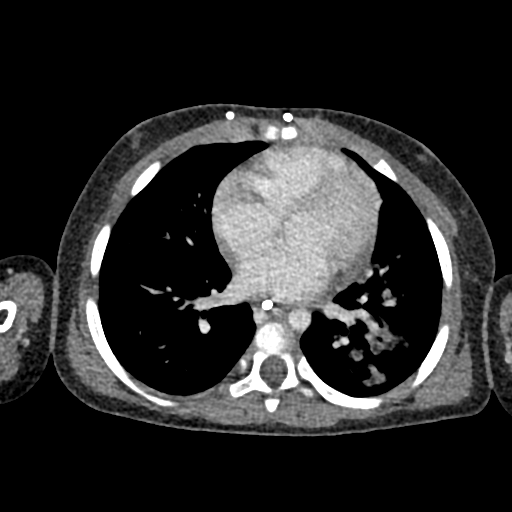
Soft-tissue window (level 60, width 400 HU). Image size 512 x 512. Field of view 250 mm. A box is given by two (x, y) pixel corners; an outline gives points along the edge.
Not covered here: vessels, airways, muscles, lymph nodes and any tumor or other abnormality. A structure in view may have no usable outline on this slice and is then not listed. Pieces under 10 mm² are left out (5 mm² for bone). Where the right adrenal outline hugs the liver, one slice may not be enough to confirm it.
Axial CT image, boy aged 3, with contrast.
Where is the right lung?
Outline (241, 142) (262, 142) (264, 147) (234, 165) (215, 186) (209, 211) (203, 208) (203, 213) (209, 217) (217, 250) (229, 270) (229, 280) (221, 290) (212, 287) (206, 295) (198, 294) (189, 299) (174, 294) (170, 298) (173, 302) (182, 301) (177, 310) (190, 308) (196, 312) (200, 334) (205, 335) (212, 329) (208, 317) (203, 314) (221, 306) (246, 304) (255, 328) (243, 352) (217, 382) (192, 393) (168, 393) (132, 374) (120, 362) (106, 338) (100, 316) (100, 270) (106, 247) (126, 207) (173, 160) (195, 146) with a hole (141, 283) (156, 289) (168, 285) (174, 292) (154, 296) (141, 288).
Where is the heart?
Outline (291, 143) (316, 144) (345, 156) (369, 178) (378, 196) (373, 249) (363, 270) (330, 295) (301, 300) (264, 293) (243, 281) (222, 254) (213, 225) (214, 198) (222, 181) (256, 154).
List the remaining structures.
Spinal canal: (260, 356)-(286, 383)
Left lung: outline (353, 155) (398, 185) (410, 198) (425, 222) (441, 272) (439, 319) (427, 353) (402, 381) (386, 391) (365, 396) (349, 395) (329, 385) (316, 373) (300, 346) (300, 339) (311, 325) (315, 313) (337, 320) (348, 329) (363, 323) (363, 338) (374, 355) (408, 344) (383, 319) (364, 307) (368, 301) (366, 292) (356, 299) (359, 306) (353, 309) (334, 299) (352, 284) (361, 285) (370, 278) (382, 277) (389, 268) (372, 258) (383, 200) (375, 181) with a hole (387, 287) (397, 298) (392, 307) (384, 307) (380, 303) (380, 293) with a hole (338, 334) (347, 335) (364, 350) (361, 361) (354, 362) (346, 349) (331, 346) with a hole (370, 363) (386, 378) (382, 383) (369, 387) (363, 380) (368, 376) (367, 365)
Esophagus: (252, 294)-(287, 316)
Bones: (0, 301)-(15, 331); outline (89, 301) (91, 301) (95, 305) (105, 340) (130, 382) (145, 394) (166, 401) (168, 403) (167, 404) (160, 404) (138, 392) (118, 377) (108, 366) (98, 351) (88, 326) (86, 316) (86, 305); outline (105, 227) (108, 228) (109, 234) (99, 267) (97, 271) (94, 273) (90, 266) (92, 251) (96, 238) (102, 229); (132, 164)-(158, 193); outline (268, 324) (279, 325) (283, 339) (283, 345) (280, 351) (278, 353) (272, 353) (267, 356) (259, 366) (259, 375) (267, 386) (268, 390) (261, 391) (252, 389) (241, 395) (234, 396) (231, 393) (230, 388) (232, 385) (242, 380) (250, 373) (254, 362) (254, 356) (259, 349) (256, 343) (256, 336) (259, 330); (266, 400)-(277, 410); (267, 127)-(276, 137); (282, 127)-(296, 138); outline (284, 354) (288, 355) (296, 366) (302, 359) (305, 360) (312, 371) (325, 384) (334, 390) (353, 398) (376, 399) (378, 403) (375, 406) (369, 408) (347, 407) (333, 403) (325, 398) (310, 381) (298, 373) (296, 375) (296, 384) (291, 387) (283, 388) (282, 383) (288, 372) (287, 365) (283, 357); (376, 161)-(394, 177); outline (444, 327) (447, 329) (447, 339) (443, 351) (432, 370) (420, 382) (416, 383) (416, 378) (420, 367) (438, 334); outline (430, 222) (432, 222) (437, 227) (447, 246) (451, 263) (451, 282) (449, 284) (445, 281) (442, 273) (438, 253) (429, 228)
Skin surface: outline (202, 104) (340, 110) (382, 122) (426, 146) (465, 190) (485, 225) (497, 264) (510, 272) (510, 411) (489, 405) (472, 415) (455, 419) (313, 437) (192, 431) (154, 425) (95, 409) (81, 401) (61, 381) (53, 365) (48, 365) (41, 377) (23, 394) (1, 403) (1, 258) (20, 254) (46, 258) (53, 254) (82, 189) (106, 153) (137, 124) (159, 114)